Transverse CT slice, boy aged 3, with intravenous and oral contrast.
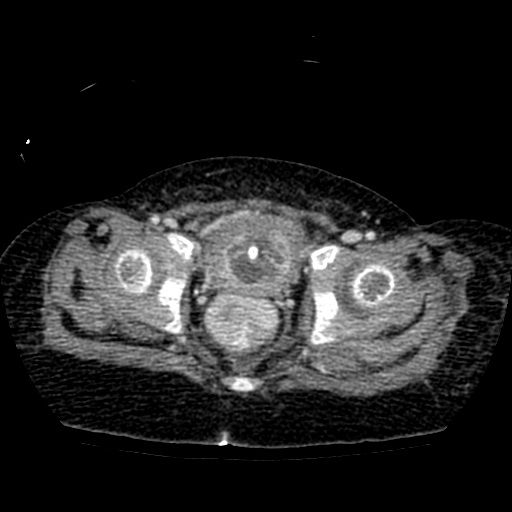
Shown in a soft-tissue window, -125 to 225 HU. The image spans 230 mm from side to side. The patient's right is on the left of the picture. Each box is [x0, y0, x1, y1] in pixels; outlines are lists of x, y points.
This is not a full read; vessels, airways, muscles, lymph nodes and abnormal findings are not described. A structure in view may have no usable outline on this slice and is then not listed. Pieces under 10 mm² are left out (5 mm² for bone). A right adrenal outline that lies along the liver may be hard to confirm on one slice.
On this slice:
- Head of the right femur: [115, 249, 151, 291]
- Bladder: outline 246,212 282,216 302,230 299,272 288,289 256,296 218,289 207,282 203,248 209,226 224,216
- Rectum: outline 223,292 264,298 272,300 277,305 279,323 267,346 255,352 230,355 212,338 204,326 204,315 210,301
- Head of the left femur: [352, 264, 394, 306]
- Remaining bones: outline 170,278 172,281 180,280 183,282 181,293 179,295 179,299 177,302 179,315 178,323 180,327 179,330 176,332 166,328 174,320 174,315 169,308 170,306 166,303 162,303 159,298 160,290 164,283; [169, 235, 193, 259]; [234, 379, 251, 389]; [311, 246, 337, 269]; outline 329,292 333,295 337,308 333,317 328,320 329,324 326,325 320,333 326,338 330,337 332,339 315,343 312,340 312,336 316,328 318,311 315,295 317,293 324,294
- Body surface (skin): outline 218,156 257,156 300,162 358,182 422,220 469,218 510,228 510,303 483,371 463,404 444,426 427,435 396,441 251,450 152,443 93,433 67,424 54,412 26,367 1,302 1,248 33,221 53,210 114,195 155,172 183,162